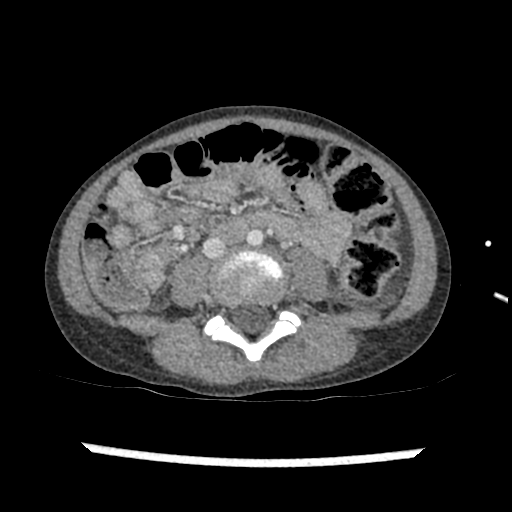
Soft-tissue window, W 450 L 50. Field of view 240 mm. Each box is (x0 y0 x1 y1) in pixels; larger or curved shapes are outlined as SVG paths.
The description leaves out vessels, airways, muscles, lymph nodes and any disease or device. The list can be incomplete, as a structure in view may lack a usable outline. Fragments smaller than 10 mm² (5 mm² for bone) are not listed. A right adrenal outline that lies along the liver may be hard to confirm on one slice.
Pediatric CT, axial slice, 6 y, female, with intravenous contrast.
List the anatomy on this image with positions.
| Organ or tissue | Where |
|---|---|
| Small intestine | outline M244 120L283 133L284 152L320 171L329 207L352 223L336 268L324 263L301 244L290 247L288 241H278L268 227L252 228L241 243L228 244L216 236L203 235L186 223H177L168 229V233L178 245L179 252L152 294L135 280L114 240L110 225L91 215L96 200L139 154Z |
| Large intestine | outline M89 219L99 220L107 225L111 238L120 251L134 282L148 292L150 302L144 310L114 312L106 308L94 294L84 270L82 258V231Z; outline M287 134L311 138L324 148L330 142L349 146L374 164L390 182L394 207L401 220L398 242L402 263L386 281L375 301L354 299L339 287L338 269L354 223L330 204L321 165L299 161L286 152L283 139Z |
| Bones | outline M283 312H290L294 314L299 319L298 326L292 333L284 335L271 343L262 352L260 357L254 361L250 360L245 352L238 346L227 341L214 339L205 331L207 323L212 318L219 316L234 332L248 343L254 344L270 333Z; outline M243 252H254L269 257L278 265L280 269V275L278 277L267 275L253 261L239 263L237 262V257Z |
| Skin surface | outline M248 106L291 108L330 120L381 152L418 186L441 224L450 257L449 291L437 324L421 346L396 365L359 381L319 390L215 399L131 379L98 367L66 339L54 318L46 293V255L64 208L100 167L162 126L205 110Z |